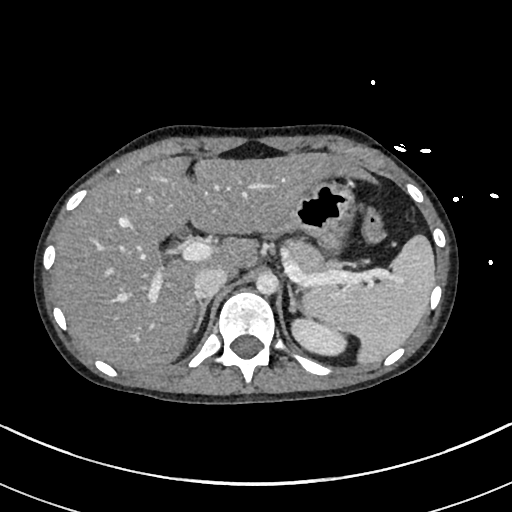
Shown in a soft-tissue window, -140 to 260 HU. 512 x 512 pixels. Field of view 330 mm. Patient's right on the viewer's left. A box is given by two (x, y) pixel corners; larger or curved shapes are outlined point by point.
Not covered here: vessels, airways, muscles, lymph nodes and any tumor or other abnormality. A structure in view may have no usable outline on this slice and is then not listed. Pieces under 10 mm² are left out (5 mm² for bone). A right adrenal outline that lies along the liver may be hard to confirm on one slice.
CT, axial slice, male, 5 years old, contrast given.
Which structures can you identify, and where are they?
[{"structure": "spinal canal", "location": ["(232, 336)-(260, 357)"]},
{"structure": "liver", "location": ["outline (309, 153) (347, 160) (377, 183) (355, 176) (329, 176) (308, 187) (281, 222) (263, 231) (214, 233) (200, 229) (188, 219) (158, 242) (161, 261) (165, 265) (171, 260) (203, 261) (215, 246) (227, 238) (254, 238) (257, 242) (254, 263) (239, 268) (234, 277) (230, 278) (225, 270) (213, 266) (194, 277) (195, 314) (182, 349) (171, 361) (152, 368) (130, 369) (99, 359) (76, 342) (53, 287) (56, 239) (64, 222) (94, 190) (133, 170) (174, 157) (190, 158) (185, 175) (195, 184) (194, 167) (202, 160) (249, 160)"]},
{"structure": "gallbladder", "location": ["(176, 226)-(190, 239)"]},
{"structure": "spleen", "location": ["outline (416, 235) (422, 235) (429, 241) (433, 253) (434, 275) (425, 310) (410, 334) (394, 350) (381, 359) (359, 363) (356, 359) (360, 339) (313, 316) (301, 298) (309, 291) (324, 288) (344, 289) (357, 284) (371, 287) (386, 279) (401, 282) (402, 278) (392, 272) (392, 264)"]},
{"structure": "stomach", "location": ["outline (321, 183) (336, 183) (345, 186) (351, 191) (355, 203) (353, 218) (345, 239) (340, 251) (335, 255) (329, 254) (317, 238) (301, 229) (286, 232) (270, 231) (288, 218) (298, 201) (310, 189)"]},
{"structure": "pancreas", "location": ["outline (291, 238) (298, 239) (310, 244) (315, 247) (327, 261) (331, 259) (337, 260) (340, 263) (341, 267) (330, 268) (318, 272) (304, 271) (290, 258) (290, 252) (284, 243) (286, 240)", "(308, 284)-(337, 289)"]},
{"structure": "large intestine", "location": ["(359, 202)-(386, 244)"]},
{"structure": "right adrenal gland", "location": ["outline (206, 301) (207, 303) (199, 326) (197, 330) (193, 333) (193, 329) (197, 323) (201, 307) (203, 303)"]},
{"structure": "left adrenal gland", "location": ["outline (287, 283) (289, 283) (290, 285) (294, 299) (309, 315) (310, 318) (306, 317) (297, 308) (295, 312) (290, 311) (289, 308) (291, 301)"]},
{"structure": "left kidney", "location": ["(291, 319)-(346, 355)"]},
{"structure": "bones", "location": ["(44, 246)-(54, 268)", "(53, 308)-(66, 329)", "(66, 190)-(86, 209)", "(95, 361)-(116, 376)", "outline (212, 334) (214, 334) (218, 339) (219, 347) (197, 365) (190, 366) (189, 363) (198, 354) (206, 340)", "outline (241, 293) (252, 293) (259, 296) (267, 303) (273, 317) (273, 334) (269, 344) (268, 362) (266, 365) (257, 365) (249, 381) (246, 380) (238, 366) (225, 365) (217, 360) (224, 352) (224, 338) (219, 329) (220, 314) (224, 304) (233, 296) with a hole (246, 332) (255, 335) (264, 344) (264, 348) (251, 359) (238, 357) (229, 347) (234, 338)", "outline (297, 355) (315, 362) (327, 368) (329, 371) (323, 375) (313, 374) (309, 372) (299, 362) (295, 357)", "(384, 348)-(404, 365)", "(407, 184)-(423, 202)", "(430, 286)-(441, 308)", "(433, 228)-(445, 246)"]},
{"structure": "skin surface", "location": ["outline (179, 124) (226, 127) (337, 124) (363, 132) (394, 153) (437, 197) (451, 224) (457, 246) (458, 272) (453, 306) (440, 336) (427, 354) (406, 371) (364, 389) (329, 397) (268, 403) (211, 405) (166, 401) (105, 387) (80, 374) (53, 343) (36, 304) (34, 260) (42, 230) (58, 200) (89, 170) (139, 136)"]}]